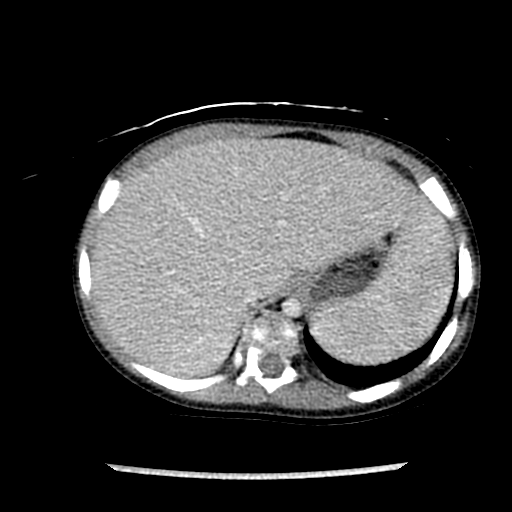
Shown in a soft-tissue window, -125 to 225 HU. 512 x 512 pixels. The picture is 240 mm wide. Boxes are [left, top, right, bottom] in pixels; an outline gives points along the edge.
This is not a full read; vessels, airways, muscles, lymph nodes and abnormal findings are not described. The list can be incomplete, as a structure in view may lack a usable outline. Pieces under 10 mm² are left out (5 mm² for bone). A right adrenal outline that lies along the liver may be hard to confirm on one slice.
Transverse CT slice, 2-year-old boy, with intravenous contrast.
On this slice:
[{"structure": "vertebral canal", "location": ["[259, 352, 284, 374]"]},
{"structure": "left lung", "location": ["outline 306,335 308,335 327,356 341,364 355,368 377,368 379,366 385,366 423,348 429,342 433,343 428,353 417,364 404,373 375,383 352,385 337,381 325,373 310,354 306,345"]},
{"structure": "esophagus", "location": ["[286, 271, 307, 290]"]},
{"structure": "liver", "location": ["outline 228,138 309,141 343,148 378,162 406,180 437,210 449,228 454,246 448,245 431,221 423,217 407,218 380,236 358,243 319,265 309,269 290,269 278,291 254,302 247,309 230,352 214,369 191,376 176,376 153,369 125,351 100,316 92,278 96,235 120,191 145,167 184,146"]},
{"structure": "spleen", "location": ["outline 418,222 428,224 451,254 453,282 441,319 420,345 395,359 353,363 330,355 312,334 310,314 349,303 364,295 384,270 394,240"]},
{"structure": "stomach", "location": ["outline 372,241 379,241 385,246 386,256 379,275 365,291 350,300 332,305 318,306 307,301 305,297 307,287 321,268"]},
{"structure": "bone", "location": ["[79, 251, 91, 292]", "[99, 179, 119, 212]", "outline 136,365 147,367 157,372 179,379 211,379 214,381 207,387 182,392 170,389 155,382 144,375 136,367", "[235, 350, 242, 365]", "outline 250,347 257,348 260,352 257,355 257,367 262,373 262,378 279,378 285,369 289,367 292,368 296,374 292,380 280,385 271,392 269,392 258,382 253,375 248,375 245,378 244,384 241,385 237,383 237,379 245,371 247,366 247,354", "outline 390,382 397,382 398,386 389,393 371,401 362,402 353,399 349,396 353,392 359,392 376,385", "outline 432,177 435,179 444,192 454,212 452,215 448,216 440,210 420,187 421,184", "[429, 319, 456, 363]", "[459, 244, 472, 296]"]},
{"structure": "body surface (skin)", "location": ["outline 226,115 318,120 366,128 413,146 445,172 459,193 473,226 479,251 480,280 469,342 460,359 443,378 415,397 382,411 339,419 299,419 202,411 176,405 128,380 100,354 82,323 72,283 74,244 92,197 113,166 146,138 178,124"]}]